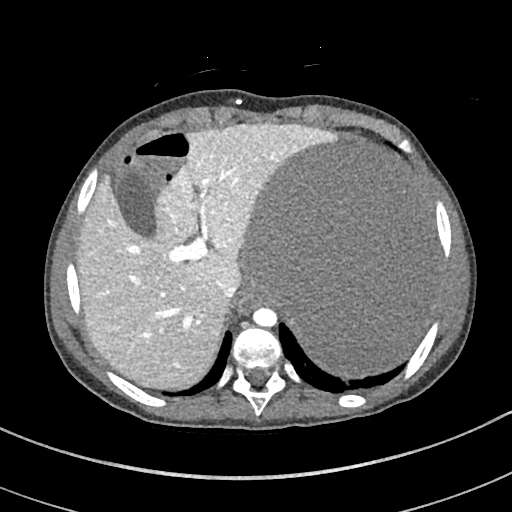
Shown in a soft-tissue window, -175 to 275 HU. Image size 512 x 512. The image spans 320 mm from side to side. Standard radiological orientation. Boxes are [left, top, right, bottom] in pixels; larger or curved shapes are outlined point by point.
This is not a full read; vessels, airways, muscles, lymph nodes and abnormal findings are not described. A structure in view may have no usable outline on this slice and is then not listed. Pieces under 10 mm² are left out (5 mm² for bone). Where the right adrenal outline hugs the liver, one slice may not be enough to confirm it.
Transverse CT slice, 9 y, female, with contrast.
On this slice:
| Organ or tissue | Where |
|---|---|
| Spinal canal | outline 252,369 261,369 264,371 266,378 263,383 255,385 249,380 247,373 |
| Right lung | outline 227,334 230,335 231,341 229,344 229,352 225,358 225,364 221,374 213,384 199,391 192,392 191,390 208,375 212,367 216,363 218,355 220,353 220,349 222,347 222,343 224,341 224,337 |
| Left lung | outline 281,326 284,326 291,333 305,357 313,365 322,372 339,379 339,385 341,387 339,390 330,391 321,389 309,383 300,376 295,369 292,361 284,354 284,348 280,340; outline 392,371 395,371 395,374 383,383 376,383 374,385 369,386 361,386 355,384 355,382 357,381 362,382 366,378 380,376 382,374 387,374 |
| Esophagus | outline 245,284 249,284 256,288 262,298 259,307 250,313 239,312 234,307 233,304 233,297 236,290 240,286 |
| Liver | outline 248,124 308,126 331,131 338,138 295,151 271,172 263,184 239,243 236,257 239,280 223,293 228,300 215,356 206,372 193,384 181,389 157,389 137,383 102,357 90,338 84,319 77,252 97,188 106,173 123,224 136,236 151,239 158,232 158,196 188,159 191,143 186,134 |
| Gallbladder | outline 129,171 134,171 141,175 147,181 150,188 156,217 156,232 151,237 140,235 129,228 118,207 116,188 123,175 |
| Stomach | outline 341,135 381,146 416,174 435,210 443,264 439,305 422,340 397,366 363,377 335,375 320,367 280,315 265,303 259,288 244,277 239,261 252,214 269,179 296,154 311,147 333,144 |
| Large intestine | outline 173,130 178,130 185,136 188,142 188,150 182,165 158,191 155,192 149,180 136,169 128,169 121,175 116,173 117,167 132,148 155,136 |
| Bones | outline 69,266 73,267 77,277 77,285 79,290 79,308 76,311 72,306 68,293 67,272; outline 93,172 96,173 95,188 87,205 82,211 80,211 78,209 78,197 85,181; outline 111,373 125,380 148,395 162,400 163,404 147,405 134,399 120,389 111,380 109,376 109,374; [220, 370, 230, 384]; outline 250,328 259,328 270,333 279,345 278,356 272,359 265,367 248,367 234,356 234,344 236,339 242,332; outline 239,372 242,374 244,379 249,384 249,388 253,392 264,392 267,389 268,381 274,373 276,373 281,378 284,385 281,389 275,392 269,398 259,413 257,413 248,398 234,388 234,383 238,378; [286, 365, 297, 380]; outline 348,395 360,396 364,401 363,403 355,407 345,407 340,404 340,399 343,396; [401, 141, 409, 150]; outline 434,325 436,326 435,336 425,359 411,375 407,376 406,371 410,359; outline 438,204 441,204 444,208 449,221 450,243 449,251 447,253 444,250 438,233 436,213 436,208 |
| Skin surface | outline 222,88 264,96 336,96 377,108 397,119 415,136 449,184 465,218 475,255 477,278 473,316 457,358 418,396 371,417 332,425 265,433 181,429 147,423 116,409 85,387 61,360 46,324 44,268 52,228 73,183 97,148 133,115 182,94 |